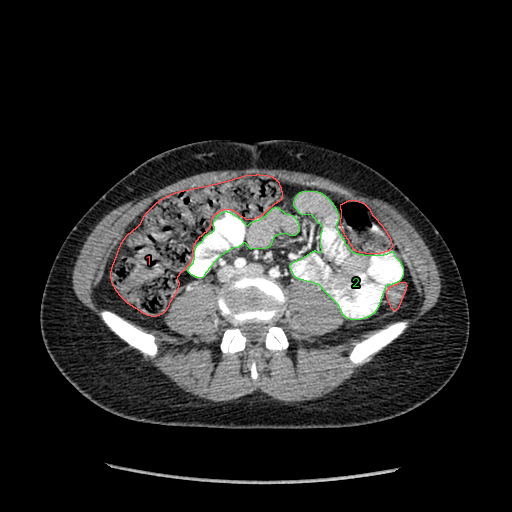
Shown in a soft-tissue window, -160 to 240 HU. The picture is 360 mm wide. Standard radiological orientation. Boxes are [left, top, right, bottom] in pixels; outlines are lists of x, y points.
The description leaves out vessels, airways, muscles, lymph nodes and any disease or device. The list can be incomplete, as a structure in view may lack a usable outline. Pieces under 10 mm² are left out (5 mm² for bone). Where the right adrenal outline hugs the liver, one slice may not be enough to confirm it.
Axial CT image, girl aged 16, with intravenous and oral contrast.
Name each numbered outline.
1: large intestine
2: small intestine
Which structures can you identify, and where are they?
Small intestine: outline 274,207 296,218 299,231 295,235 278,234 273,238 270,246 265,248 251,249 244,242 222,254 203,277 196,277 187,271 193,262 196,245 213,230 213,221 221,212 230,212 247,225 260,219; outline 302,191 320,192 333,203 338,214 337,229 353,252 382,255 393,251 400,261 403,267 401,279 385,287 379,305 371,315 360,319 345,317 318,284 293,275 289,267 292,262 314,250 321,250 322,227 310,214 299,213 293,205 294,198
Large intestine: outline 256,174 275,178 281,187 281,199 254,219 245,219 231,209 215,214 210,227 195,242 191,261 177,277 177,291 163,313 147,315 118,294 112,285 110,271 120,243 156,202 175,192; [340, 200, 392, 253]; [386, 282, 407, 310]
Skeleton: outline 105,312 112,313 140,331 152,335 154,337 154,343 156,345 155,353 151,355 145,353 122,338 104,320 103,314; [219, 300, 228, 314]; [221, 329, 245, 353]; [235, 310, 274, 322]; [236, 280, 250, 287]; [252, 365, 257, 378]; outline 258,280 267,280 274,283 281,291 284,299 282,301 278,301 276,299 269,298 254,285 254,283; [266, 327, 287, 350]; outline 399,323 402,323 404,327 388,343 361,361 355,362 350,358 352,351 357,344 361,343 380,331 385,330 390,326
Outer skin contour: outline 207,140 295,140 332,148 378,172 424,214 451,253 463,284 469,314 465,351 455,372 440,390 410,411 368,425 223,429 156,425 126,419 91,402 65,378 46,349 40,326 44,288 62,244 85,213 132,170 162,152